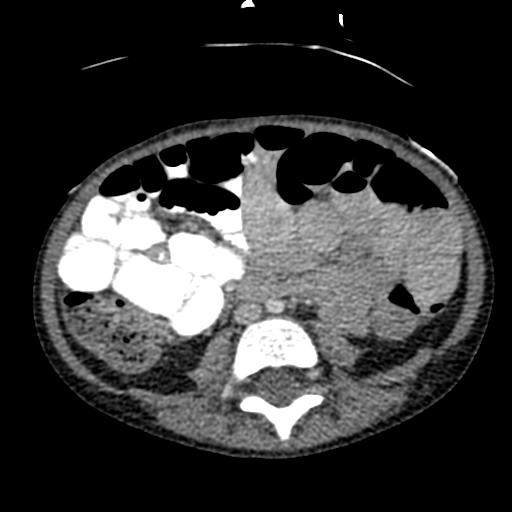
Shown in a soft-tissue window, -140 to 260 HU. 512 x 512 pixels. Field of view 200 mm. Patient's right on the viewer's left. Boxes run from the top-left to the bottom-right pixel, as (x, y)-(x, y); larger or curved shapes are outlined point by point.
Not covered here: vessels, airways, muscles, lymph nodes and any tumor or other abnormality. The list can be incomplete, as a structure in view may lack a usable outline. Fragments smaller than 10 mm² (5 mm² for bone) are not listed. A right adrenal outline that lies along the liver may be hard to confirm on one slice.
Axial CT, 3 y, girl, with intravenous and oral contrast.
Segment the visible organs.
The small intestine is at outline (272, 125) (322, 128) (365, 138) (394, 150) (425, 171) (445, 193) (459, 223) (460, 262) (452, 292) (448, 295) (430, 293) (391, 275) (369, 303) (366, 331) (355, 334) (330, 324) (309, 307) (278, 293) (278, 282) (301, 256) (298, 246) (265, 249) (250, 256) (217, 320) (200, 335) (184, 339) (163, 320) (128, 301) (107, 293) (75, 290) (63, 285) (57, 274) (57, 264) (64, 243) (89, 196) (108, 175) (138, 158) (186, 140). Large intestine at outline (59, 290) (113, 298) (160, 322) (172, 335) (164, 355) (153, 367) (137, 373) (121, 372) (106, 365) (87, 351) (69, 330) (62, 316); outline (288, 250) (294, 250) (297, 253) (297, 258) (286, 271) (267, 281) (255, 284) (250, 287) (246, 287) (242, 283) (242, 279) (248, 272) (254, 258) (263, 255) (282, 254); outline (391, 278) (400, 280) (432, 298) (447, 301) (436, 315) (409, 336) (398, 341) (380, 338) (374, 332) (371, 322) (376, 294) (381, 285). The bones are at outline (268, 319) (290, 321) (301, 328) (313, 346) (316, 361) (310, 366) (297, 366) (288, 363) (278, 366) (264, 365) (243, 377) (237, 376) (234, 373) (234, 364) (243, 334) (250, 325) (259, 324); outline (307, 394) (319, 395) (322, 397) (322, 399) (318, 404) (308, 408) (294, 422) (286, 439) (281, 438) (275, 424) (269, 420) (264, 413) (257, 411) (246, 411) (240, 406) (246, 398) (255, 396) (261, 398) (276, 408) (282, 408) (289, 406) (295, 400). Skin surface: outline (268, 116) (354, 122) (404, 138) (430, 152) (451, 171) (483, 225) (493, 260) (495, 285) (491, 313) (481, 344) (463, 376) (436, 403) (390, 429) (350, 445) (287, 459) (248, 459) (202, 451) (155, 437) (121, 423) (83, 401) (58, 376) (44, 354) (34, 323) (32, 282) (40, 246) (56, 213) (70, 193) (108, 159) (127, 148) (184, 126).